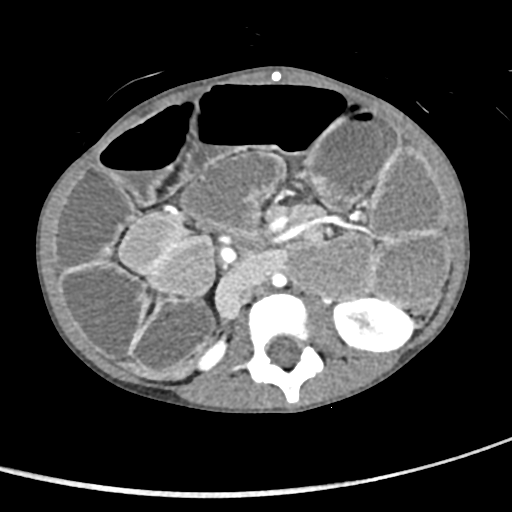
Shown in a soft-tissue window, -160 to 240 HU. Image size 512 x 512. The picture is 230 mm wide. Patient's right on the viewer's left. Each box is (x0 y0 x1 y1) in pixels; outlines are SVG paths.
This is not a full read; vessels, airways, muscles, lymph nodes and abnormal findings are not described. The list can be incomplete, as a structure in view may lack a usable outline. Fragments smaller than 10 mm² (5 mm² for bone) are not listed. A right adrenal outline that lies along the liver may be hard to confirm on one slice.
Transverse CT slice, 5-year-old female, with contrast.
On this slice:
The small bowel is at outline M219 82L326 86L343 92L390 120L402 141L414 147L425 160L445 203L447 217L443 232L448 243L449 263L446 277L437 291L419 303L400 305L372 293L334 298L296 285L284 272V250L290 244L323 240L354 231L363 233L377 244L381 234L373 230L369 222L373 187L345 211L330 210L311 187L304 155L282 154L285 165L283 179L259 198L265 246L244 259L230 236L216 230L207 234L213 249L215 273L213 282L201 298L211 309L214 321L203 342L182 361L163 370H149L130 357L109 358L96 350L74 323L59 292L53 232L62 199L100 148L117 134L164 106Z. Large bowel at outline M213 335L216 336L215 338L198 356L195 365L190 373L186 377L180 379L144 378L123 369L115 363L117 361H128L142 370L148 372H166L186 361Z; outline M440 292L441 294L439 299L426 322L420 328H415L413 319L410 315V311Z. Right kidney: outline M219 341H222L225 344V350L223 355L209 369L205 371L200 370L197 366L199 359L212 345Z. Duodenum: outline M274 250L281 252L280 266L259 283L247 287L240 292L239 308L235 316L231 318L222 316L216 305V289L225 274L246 261Z. Left kidney: outline M361 298L380 299L403 311L412 324V332L408 339L395 349L379 352L358 349L347 343L340 336L334 323V309L338 304Z. The bone is at outline M273 294H287L301 301L305 309L303 325L307 335L304 339L284 332L272 336L264 346L269 362L289 373L300 361L304 349L310 347L323 365L320 371L302 382L295 402H289L279 386L255 381L246 365L254 356L249 325L250 311L255 303Z. The body surface (skin) is at outline M262 68L299 70L375 96L409 116L440 147L457 175L467 212L469 263L459 301L440 332L395 372L355 395L314 409L294 413L207 411L128 391L85 364L60 336L49 315L36 264V231L44 201L66 168L142 103L179 86L218 82Z.